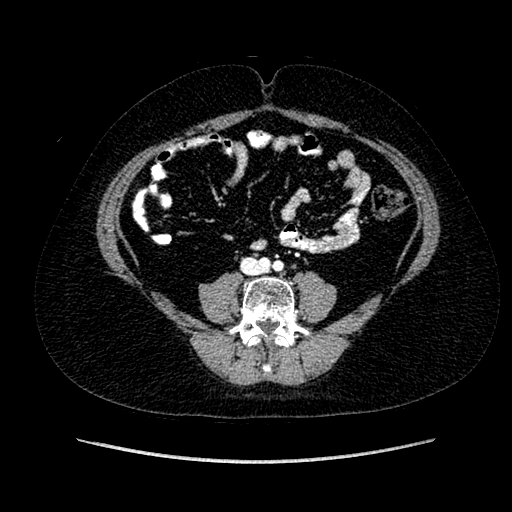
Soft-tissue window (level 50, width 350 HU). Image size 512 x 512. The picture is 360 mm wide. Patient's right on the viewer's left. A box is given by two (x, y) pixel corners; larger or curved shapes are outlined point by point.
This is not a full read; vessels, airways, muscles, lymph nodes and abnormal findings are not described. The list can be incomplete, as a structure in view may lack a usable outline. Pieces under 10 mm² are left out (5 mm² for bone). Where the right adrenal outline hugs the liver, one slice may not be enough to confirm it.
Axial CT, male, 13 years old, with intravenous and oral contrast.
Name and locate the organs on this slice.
Small intestine: outline (210, 134) (219, 134) (243, 146) (248, 154) (247, 164) (239, 179) (229, 185) (228, 181) (236, 174) (238, 161) (236, 159) (231, 161) (228, 150) (218, 142) (209, 143) (203, 148) (184, 150) (167, 160) (163, 166) (168, 176) (157, 181) (155, 185) (160, 190) (170, 192) (172, 206) (169, 209) (161, 204) (158, 197) (149, 195) (145, 206) (151, 226) (155, 231) (166, 234) (176, 234) (183, 231) (200, 231) (201, 233) (195, 236) (178, 237) (167, 245) (161, 245) (132, 217) (134, 196) (140, 187) (149, 183) (152, 162) (158, 154) (180, 142); (219, 230)-(237, 241); outline (254, 130) (264, 131) (272, 136) (277, 136) (279, 134) (286, 136) (291, 132) (300, 133) (304, 130) (311, 130) (316, 132) (321, 137) (324, 144) (325, 153) (322, 158) (316, 158) (308, 154) (299, 153) (295, 147) (286, 147) (280, 151) (273, 151) (267, 143) (260, 147) (252, 147) (252, 143) (246, 135); outline (257, 236) (263, 236) (268, 239) (266, 246) (261, 250) (249, 249) (249, 244) (254, 241); outline (343, 150) (354, 153) (357, 166) (371, 179) (357, 217) (359, 240) (350, 245) (318, 253) (307, 253) (280, 243) (277, 236) (284, 224) (281, 210) (301, 186) (308, 188) (313, 201) (310, 204) (301, 203) (296, 207) (295, 222) (297, 229) (307, 236) (321, 238) (332, 233) (332, 224) (350, 209) (346, 203) (348, 187) (344, 181) (348, 171) (342, 167) (336, 167) (330, 171) (325, 165) (330, 158); 42.8 cm²
Large intestine: outline (380, 183) (387, 184) (394, 188) (402, 190) (406, 192) (411, 198) (408, 206) (404, 211) (396, 218) (389, 221) (377, 220) (371, 208) (371, 196) (373, 187) (375, 184); 5.8 cm²
Bones: outline (266, 277) (282, 280) (289, 286) (293, 295) (294, 322) (308, 332) (306, 334) (295, 331) (293, 341) (287, 346) (276, 343) (275, 339) (278, 335) (275, 330) (280, 324) (277, 318) (272, 319) (273, 315) (262, 316) (255, 321) (262, 332) (255, 335) (259, 340) (251, 345) (243, 342) (239, 331) (230, 332) (232, 328) (240, 324) (243, 318) (242, 308) (246, 293) (245, 287) (247, 288) (257, 278); (263, 365)-(269, 371)
Skin surface: outline (222, 64) (244, 64) (265, 77) (291, 64) (320, 64) (336, 68) (372, 84) (397, 100) (428, 133) (460, 182) (485, 231) (499, 277) (499, 312) (489, 345) (478, 363) (453, 387) (419, 403) (371, 415) (219, 419) (162, 415) (120, 407) (78, 387) (52, 360) (38, 331) (34, 284) (48, 234) (80, 170) (105, 132) (141, 98) (177, 76)